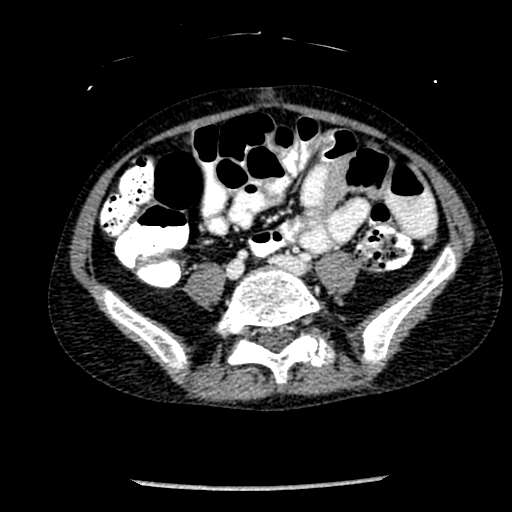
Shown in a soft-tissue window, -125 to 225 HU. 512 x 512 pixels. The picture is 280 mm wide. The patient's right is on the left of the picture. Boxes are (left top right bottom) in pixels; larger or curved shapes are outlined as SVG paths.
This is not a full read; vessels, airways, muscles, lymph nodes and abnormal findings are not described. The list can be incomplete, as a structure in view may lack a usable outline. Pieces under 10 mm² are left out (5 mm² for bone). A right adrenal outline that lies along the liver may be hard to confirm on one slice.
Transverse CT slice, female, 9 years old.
On this slice:
Large intestine: outline M176 149L187 150L197 160L203 186L199 198L187 213L188 238L175 258L180 266L179 278L173 285L161 287L146 283L120 261L114 251L116 239L101 229L99 217L105 199L117 191L124 170L135 156H159Z; outline M379 202L389 208L392 227L408 237L413 243L414 249L408 262L401 267L389 270H367L355 262L353 253L368 228V217L372 207Z. The small intestine is at outline M251 111L265 112L292 129L298 117L310 115L317 119L321 132L330 128H346L354 133L361 146H365L367 141L375 142L394 161L413 164L423 175L435 199L436 228L425 237H412L399 227L392 209L384 201L372 198L364 221L348 241L324 253L308 251L299 244L290 243L263 257H256L248 245L251 234L270 230L303 212L300 189L316 158L314 155L289 184L282 204L257 212L248 229L232 223L224 235L211 233L201 218L204 171L184 137L200 126H217Z. The bones are at outline M106 291L110 292L133 312L165 332L173 339L182 349L185 357L184 363L178 368L167 366L159 359L155 350L140 335L113 317L105 302Z; outline M272 270H280L297 278L317 302L318 309L278 325L246 324L237 332L230 331L228 327L220 329V323L241 283L259 272Z; outline M303 335L312 337L318 343L321 339L323 340L325 343L324 349H329L333 352V360L318 366L313 365L310 360L295 361L287 368L284 378L285 381L282 382H278L272 369L262 363L246 362L232 364L228 361L242 340L254 343L274 354H278Z; outline M446 248H449L453 254L455 265L453 270L401 319L389 340L385 355L376 360L367 359L364 355L365 346L363 337L367 326L382 312L412 292L434 268Z. Skin surface: outline M288 84L331 88L373 104L412 130L452 170L481 214L501 265V300L488 334L464 360L420 383L386 393L285 411L163 403L123 393L96 380L66 354L56 338L48 311V284L56 248L68 214L87 178L126 133L171 104L214 90Z.